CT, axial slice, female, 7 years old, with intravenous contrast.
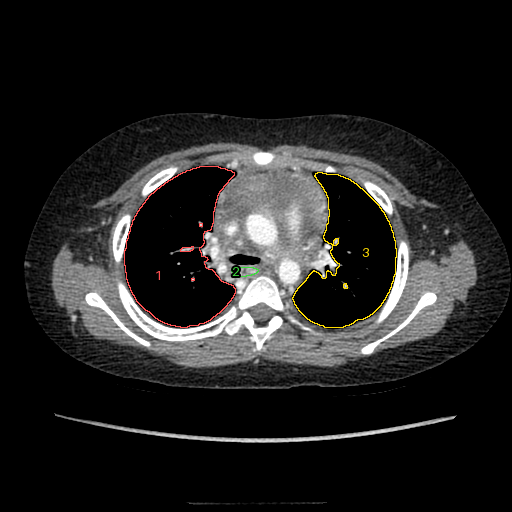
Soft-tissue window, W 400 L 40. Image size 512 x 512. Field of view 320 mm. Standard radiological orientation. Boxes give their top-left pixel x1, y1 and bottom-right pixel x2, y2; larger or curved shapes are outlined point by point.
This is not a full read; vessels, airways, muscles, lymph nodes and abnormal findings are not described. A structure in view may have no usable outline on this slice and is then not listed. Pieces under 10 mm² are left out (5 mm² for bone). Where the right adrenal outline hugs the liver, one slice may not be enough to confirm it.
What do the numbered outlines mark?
1: right lung
2: esophagus
3: left lung
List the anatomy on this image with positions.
- Spinal canal: x1=251 y1=305 x2=271 y2=322
- Right lung: outline [199, 166, 218, 166, 234, 172, 217, 196, 211, 229, 204, 232, 204, 243, 199, 249, 201, 255, 208, 259, 205, 266, 222, 281, 233, 285, 235, 293, 210, 320, 180, 327, 158, 320, 136, 301, 126, 279, 124, 250, 132, 220, 148, 196, 178, 174]
- Left lung: outline [317, 172, 338, 174, 362, 188, 384, 212, 395, 240, 395, 274, 385, 299, 372, 314, 343, 327, 324, 327, 310, 321, 292, 299, 313, 270, 324, 278, 327, 270, 334, 275, 339, 265, 330, 253, 332, 245, 323, 238, 329, 215, 328, 198, 314, 176]
- Esophagus: x1=231 y1=267 x2=258 y2=276
- Bones: outline [91, 292, 97, 294, 102, 299, 126, 328, 138, 337, 148, 342, 149, 345, 146, 346, 140, 343, 126, 333, 103, 309, 97, 306, 90, 305, 86, 301, 85, 297, 87, 294]; outline [125, 216, 129, 217, 129, 225, 123, 250, 120, 257, 117, 260, 113, 252, 113, 235, 118, 223]; outline [120, 286, 127, 291, 134, 303, 145, 315, 155, 322, 170, 328, 188, 329, 208, 324, 212, 320, 216, 320, 226, 314, 233, 307, 235, 308, 235, 316, 229, 321, 231, 323, 240, 318, 245, 312, 252, 318, 252, 327, 256, 329, 266, 328, 275, 316, 280, 317, 282, 321, 280, 326, 263, 341, 259, 349, 256, 346, 256, 342, 252, 340, 252, 334, 243, 323, 239, 324, 237, 330, 232, 334, 226, 331, 225, 325, 219, 333, 198, 339, 160, 339, 146, 332, 132, 319, 121, 300]; outline [170, 168, 174, 168, 175, 171, 169, 178, 148, 193, 143, 193, 142, 191, 144, 186, 155, 175, 163, 170]; x1=239 y1=276 x2=282 y2=309; x1=254 y1=152 x2=272 y2=164; outline [427, 292, 435, 294, 436, 299, 433, 303, 424, 306, 420, 309, 407, 324, 381, 341, 371, 352, 362, 352, 362, 349, 365, 346, 383, 338, 400, 325, 413, 311, 420, 298]; outline [367, 183, 371, 183, 383, 191, 391, 204, 391, 212, 386, 211, 367, 190, 365, 186]; outline [403, 243, 407, 247, 408, 254, 408, 268, 405, 284, 396, 304, 391, 311, 381, 320, 381, 313, 389, 299, 394, 285, 398, 264, 398, 251, 400, 245]
- Skin surface: outline [182, 112, 248, 118, 348, 114, 391, 124, 422, 139, 460, 172, 510, 254, 510, 297, 502, 312, 482, 337, 449, 361, 398, 381, 357, 387, 184, 389, 115, 377, 72, 358, 45, 333, 28, 303, 24, 259, 38, 215, 61, 174, 96, 142, 138, 120]